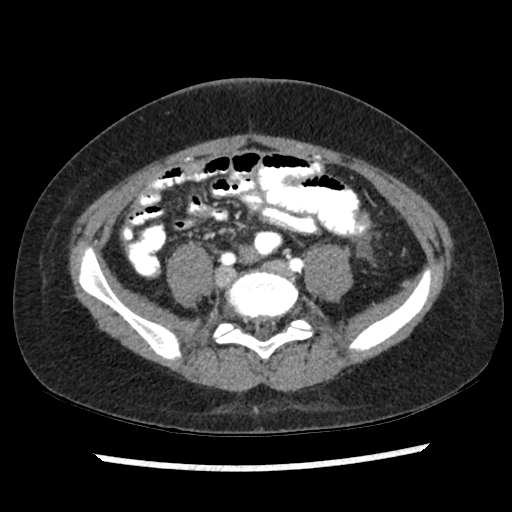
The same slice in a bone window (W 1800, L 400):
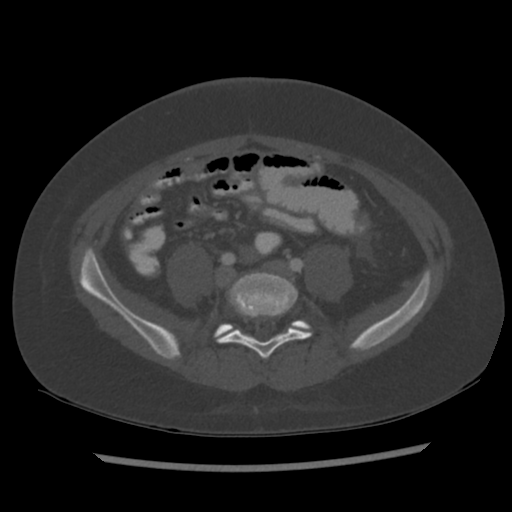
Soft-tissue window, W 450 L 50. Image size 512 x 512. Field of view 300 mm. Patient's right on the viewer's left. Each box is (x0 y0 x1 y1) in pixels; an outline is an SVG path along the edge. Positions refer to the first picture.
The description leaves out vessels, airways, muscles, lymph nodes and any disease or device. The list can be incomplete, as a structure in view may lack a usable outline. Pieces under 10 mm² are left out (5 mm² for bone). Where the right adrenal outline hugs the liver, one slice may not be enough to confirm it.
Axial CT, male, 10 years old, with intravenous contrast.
On this slice:
[{"structure": "small bowel", "location": ["outline M249 147L296 154L324 163L329 174L342 179L360 198L372 221L369 231L361 238L349 241L325 230L312 213H296L269 203L264 204L253 219H248L238 199L212 196L208 176L197 182H183L162 190L166 241L156 254L161 273L152 280L142 278L124 255L119 228L145 184L159 171L177 162Z", "outline M191 189L197 190L201 196V199L206 204L227 209L229 213L227 219L224 221H218L214 218H209L189 229L183 231L175 230L172 226V219L175 217H184L186 215V197L188 191Z", "outline M266 230L277 231L282 233L284 237L282 244L275 251L253 264L244 265L238 263V244L241 242L250 244L253 241L254 234L256 232Z"], "area": "area 53.4 cm²"},
{"structure": "large bowel", "location": ["outline M265 206H272L295 215H312L322 229L323 233L318 236L303 235L264 224L259 221L258 215Z"], "area": "area 4.2 cm²"},
{"structure": "bone", "location": ["outline M88 248L95 255L109 288L119 301L136 315L162 326L173 334L178 344V356L166 358L158 354L120 313L82 287L79 282L80 268L82 258Z", "outline M296 320H303L307 323L310 327L308 330L311 332V335L304 339H294L284 342L266 358H263L255 350L246 345L235 342L219 343L214 337V333L217 328L223 323H228L231 324L234 329H238L243 334L264 342L278 334L285 332L291 323Z", "outline M263 272L279 276L289 282L297 292L296 299L288 309L277 315L259 314L253 317L245 315L238 311L230 301V290L245 275L260 274Z", "outline M428 270L430 276L428 294L423 305L415 315L394 333L367 349H356L350 347L353 341L365 329L399 308L412 294L424 273Z"]},
{"structure": "body surface (skin)", "location": ["outline M244 77L302 80L358 98L411 130L462 181L475 201L491 238L501 280L503 313L486 364L457 393L416 413L363 427L262 437H217L137 425L94 413L50 392L30 370L20 351L14 327V275L26 223L47 185L87 143L139 107L194 84Z"]}]